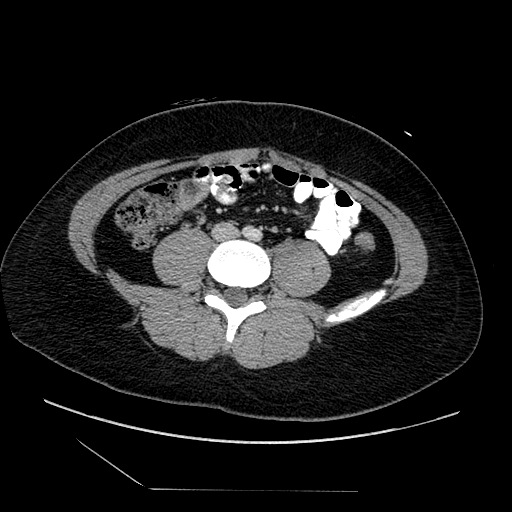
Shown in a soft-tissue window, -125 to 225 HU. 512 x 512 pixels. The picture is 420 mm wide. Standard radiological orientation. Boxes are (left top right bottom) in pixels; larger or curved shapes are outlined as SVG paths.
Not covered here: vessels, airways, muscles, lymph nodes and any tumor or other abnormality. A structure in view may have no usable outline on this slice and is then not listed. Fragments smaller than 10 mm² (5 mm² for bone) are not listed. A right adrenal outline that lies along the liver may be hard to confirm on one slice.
CT, axial slice, male aged 15, with intravenous and oral contrast.
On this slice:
Large intestine at outline M157 180L179 181L176 202L183 211L179 218L181 222L157 228L151 242L139 247L130 240L128 233L119 231L115 227L114 212L134 189Z; (353 230 376 254). Small intestine: outline M268 162L325 178L342 187L360 204L359 225L333 256L329 257L303 234L314 219L318 206L316 198L310 196L297 204L292 187L286 189L268 177L257 180L233 205H224L209 193L189 209L180 205L178 197L182 180L197 167Z. Bones at outline M210 294L217 296L231 308L234 309L245 307L254 301L262 302L265 308L259 312L252 313L246 316L237 326L233 338L231 341H229L226 337L228 319L220 309L208 305L206 303L205 297Z; (208 240 269 287); outline M382 290L384 293L380 299L366 310L342 320L329 321L327 319L332 314L337 316L340 312L357 300H361L363 298L367 300L376 292Z. Skin surface: outline M202 98L281 102L345 118L372 130L392 144L429 179L459 227L481 293L483 320L479 339L469 358L458 369L428 389L379 411L341 421L305 423L271 418L250 419L209 407L178 405L121 393L60 367L16 338L2 295L0 262L15 232L34 206L76 161L114 132L180 102Z.